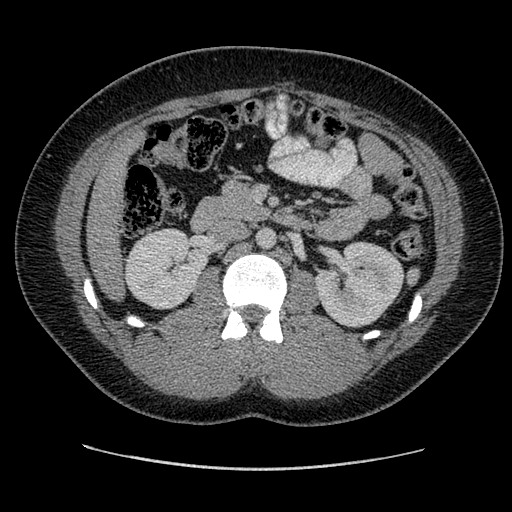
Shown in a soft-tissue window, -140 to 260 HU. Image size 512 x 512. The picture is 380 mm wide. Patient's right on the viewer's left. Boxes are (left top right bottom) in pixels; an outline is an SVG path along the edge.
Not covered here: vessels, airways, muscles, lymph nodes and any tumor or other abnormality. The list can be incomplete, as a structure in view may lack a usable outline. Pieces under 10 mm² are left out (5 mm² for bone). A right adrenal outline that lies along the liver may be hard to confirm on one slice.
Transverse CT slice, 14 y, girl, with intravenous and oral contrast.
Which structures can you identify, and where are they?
Liver: outline M142 130L145 134L138 149L126 164L120 190L117 231L124 293L119 301L114 302L102 291L88 263L86 217L92 187L102 166L120 144Z. The large intestine is at outline M249 98L261 100L265 109L256 120L234 129L223 138L207 168L191 171L165 163L154 167L165 186L184 190L185 203L181 209L172 212L161 227L139 237L126 238L121 224L124 174L152 130L160 124H177L196 114L213 116L225 106Z; outline M299 103L321 108L336 114L347 122V130L328 147H323L313 139L303 121L293 113V107Z; outline M414 224H417L421 230L425 248L424 251L413 259H400L390 251L389 244L400 230Z; outline M406 163H409L413 167L415 179L420 185L422 191L426 213L423 217L418 219L409 217L402 212L397 207L394 201L391 181Z. Right kidney at outline M167 227L185 233L188 257L202 254L208 259L189 295L181 303L157 309L145 304L133 294L126 279L125 264L130 249L139 239Z. The duodenum is at outline M207 197L223 198L234 202L236 205L228 213L218 218L203 229L197 232H193L189 228L192 212L198 202L203 198Z; outline M273 214H291L298 216L308 220L311 223V225L306 228H294L281 225L272 220L271 217Z. Pancreas: outline M228 182L248 184L257 188L267 202V214L262 218L254 220L233 218L232 215L236 211L238 204L232 197L226 195L225 193V186Z. The spinal canal is at outline M250 305H255L264 309V314L261 320L255 322L246 321L241 310L246 306Z. Small intestine: outline M276 92L288 95L285 111L290 131L316 149L329 150L343 138L354 140L369 132L403 158V167L396 175L371 180L373 192L391 205V211L385 218L370 222L359 233L342 241H324L315 236L314 229L323 214L354 202L343 191L288 181L267 167L272 141L264 120L269 100Z. Left kidney: outline M354 242H367L389 251L402 267L403 282L396 298L378 317L364 325L348 327L328 314L318 295L316 280L322 269L342 266L344 248Z. Bones at outline M86 280L89 281L92 288L96 300L95 307L89 302L84 292V283Z; (128 317 143 326); outline M231 312H237L240 315L247 331L245 335L240 338L230 337L223 339L221 335L226 326L228 316Z; outline M251 254L264 255L274 260L285 277L286 290L278 310L282 335V340L279 343L275 340L264 339L259 331L264 318L271 311L269 309L256 303L242 306L230 305L224 295L223 280L228 268L236 260Z; (364 330 379 338); outline M417 295L421 299V307L415 318L410 321L409 313Z. Skin surface at outline M215 46L317 50L354 58L389 72L425 95L454 122L489 178L503 230L501 276L493 302L478 327L448 359L410 393L376 413L343 423L311 427L286 425L257 417L209 425L175 423L150 417L118 403L94 385L46 332L24 298L14 259L16 221L28 177L52 135L80 105L121 76L166 56Z.